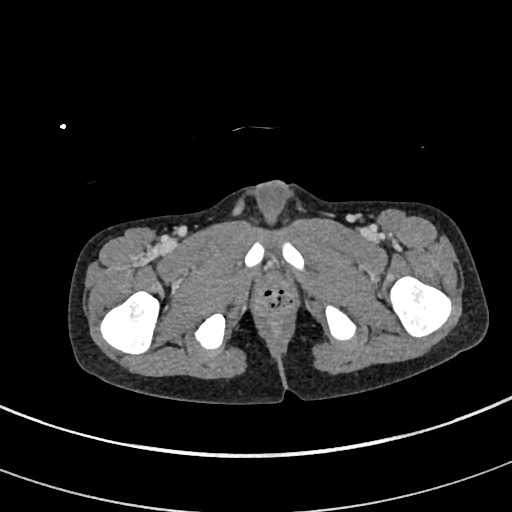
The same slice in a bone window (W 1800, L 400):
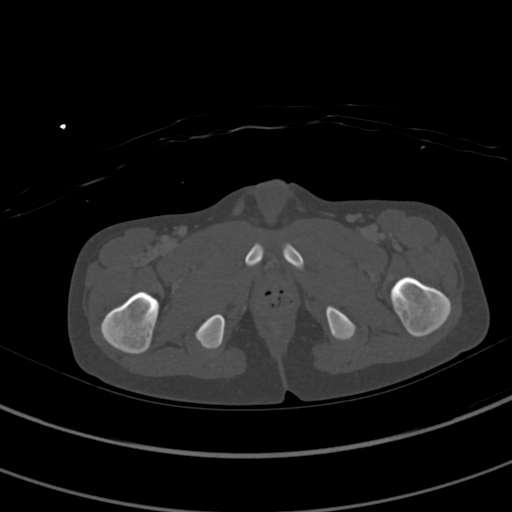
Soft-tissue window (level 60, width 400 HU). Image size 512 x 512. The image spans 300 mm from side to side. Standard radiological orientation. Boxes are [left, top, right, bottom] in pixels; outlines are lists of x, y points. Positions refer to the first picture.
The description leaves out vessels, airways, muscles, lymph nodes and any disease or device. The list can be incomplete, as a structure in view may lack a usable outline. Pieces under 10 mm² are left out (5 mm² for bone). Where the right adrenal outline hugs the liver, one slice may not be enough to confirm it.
Axial CT image, male, 7 years old, with contrast.
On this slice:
Rectum at outline 266,287 284,287 289,290 295,298 294,306 285,319 280,332 276,336 271,333 254,306 257,293; about 4.7 cm² on this slice. The prostate is at [269, 270, 281, 281]. The right proximal femur is at outline 140,291 146,292 157,300 158,310 149,346 142,352 130,353 115,347 105,339 101,331 101,323 107,313; about 8.8 cm² on this slice. Left proximal femur: outline 404,276 411,276 423,284 441,291 449,300 450,310 446,319 437,328 425,335 415,336 410,334 403,326 392,305 390,290; about 8.8 cm² on this slice. Other bones: outline 217,313 221,314 225,321 222,342 216,348 205,348 196,338 195,333 209,317; outline 255,243 258,243 263,248 263,255 259,262 252,266 248,266 245,262 245,257; outline 286,243 289,243 297,250 303,258 303,266 300,269 292,265 284,258 283,246; outline 328,306 332,306 339,310 355,326 355,330 351,337 348,339 338,339 332,335 326,317 326,308. The outer skin contour is at outline 274,180 294,184 327,200 410,201 427,204 447,215 467,243 485,295 488,324 482,339 472,348 432,369 385,387 333,399 287,397 275,403 256,405 214,405 151,397 112,386 82,368 70,342 68,299 76,261 93,236 110,226 131,220 202,210 237,190.